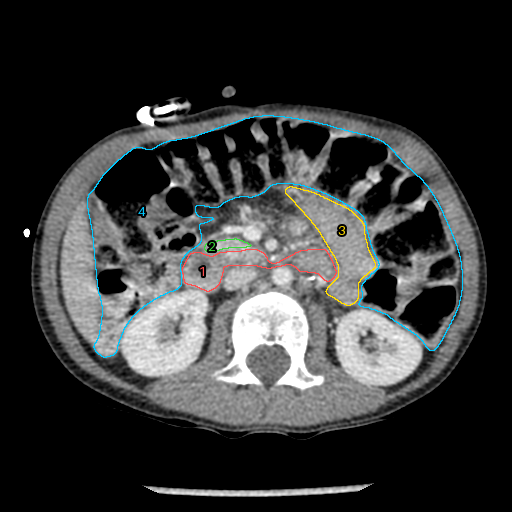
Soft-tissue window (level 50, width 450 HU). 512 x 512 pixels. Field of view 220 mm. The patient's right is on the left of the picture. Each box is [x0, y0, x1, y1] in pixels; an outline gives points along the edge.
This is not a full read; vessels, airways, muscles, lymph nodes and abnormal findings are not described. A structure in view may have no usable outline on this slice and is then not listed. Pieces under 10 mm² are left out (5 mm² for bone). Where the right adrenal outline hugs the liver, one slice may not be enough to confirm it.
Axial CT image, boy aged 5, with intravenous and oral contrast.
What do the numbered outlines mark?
1: duodenum
2: pancreas
3: small intestine
4: large intestine
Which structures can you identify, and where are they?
| Label | Position |
|---|---|
| Liver | outline 83,199 85,200 92,252 95,294 99,303 98,323 92,341 85,336 72,316 63,277 63,256 68,225; 6.2 cm² |
| Large intestine | outline 262,115 309,120 377,138 428,186 449,225 462,269 459,305 434,350 429,350 415,334 386,314 358,304 362,297 362,283 379,264 363,217 353,208 320,191 299,184 277,183 258,195 235,197 218,207 197,205 195,211 199,216 213,219 199,225 201,241 181,261 181,285 154,299 131,318 113,355 103,357 95,351 93,346 99,334 102,306 87,208 88,194 102,175 132,148 151,149 169,140 194,136; 79.7 cm² |
| Right kidney | outline 185,290 197,290 206,296 206,309 202,316 203,334 197,356 187,367 174,373 156,376 137,371 128,363 121,347 128,328 148,307; 10.0 cm² |
| Duodenum | outline 245,249 257,249 263,252 272,263 300,250 325,249 333,262 336,273 331,280 326,281 317,273 299,271 290,264 271,268 256,265 228,265 223,268 219,284 209,291 184,282 182,267 190,253 201,252 212,256 219,252; 6.0 cm² |
| Pancreas | [204, 238, 251, 252] |
| Spinal canal | [248, 348, 290, 380] |
| Small intestine | outline 289,186 314,192 340,204 362,221 375,267 358,283 358,298 354,303 346,305 326,293 327,287 338,276 338,265 318,230 285,193; 8.3 cm² |
| Left kidney | outline 358,309 379,315 411,334 420,343 419,362 407,376 387,385 376,386 360,381 340,364 336,354 336,327 342,316; 9.1 cm² |
| Bones | outline 271,291 289,296 303,310 308,328 303,362 310,374 322,376 323,381 304,389 278,384 290,367 290,355 281,344 274,348 259,344 247,354 245,364 260,382 219,384 213,377 214,372 229,364 235,354 232,341 235,313 246,300 |
| Skin surface | outline 227,101 251,107 304,104 388,120 419,136 447,167 479,229 486,262 486,294 479,324 467,349 447,377 429,393 383,419 356,427 311,434 221,432 142,415 86,386 56,356 34,308 31,260 38,222 58,181 83,153 114,132 148,126 |